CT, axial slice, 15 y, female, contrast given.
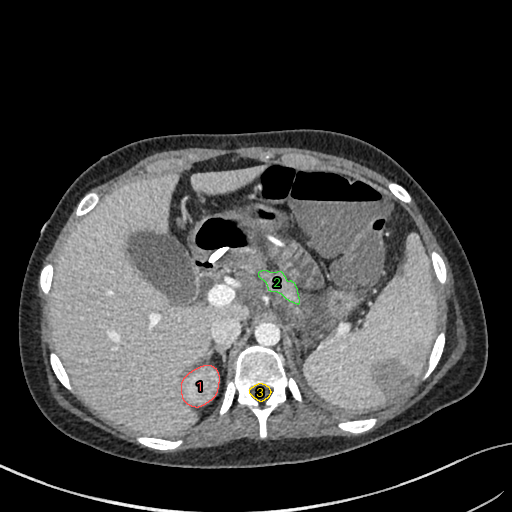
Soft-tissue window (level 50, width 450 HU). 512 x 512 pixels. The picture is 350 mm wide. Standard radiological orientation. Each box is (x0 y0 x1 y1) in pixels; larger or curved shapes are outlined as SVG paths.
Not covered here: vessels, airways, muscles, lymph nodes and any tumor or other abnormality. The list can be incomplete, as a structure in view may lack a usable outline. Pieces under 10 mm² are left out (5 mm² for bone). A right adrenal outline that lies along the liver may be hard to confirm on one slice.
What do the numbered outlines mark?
1: right kidney
2: pancreas
3: vertebral canal
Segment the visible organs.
| Label | Position |
|---|---|
| Liver | outline M165 175L177 176L168 205L167 229L137 227L126 232L122 238L126 261L173 306H224L238 302L249 311L246 320L219 317L211 324V341L205 358L182 376L178 386L181 401L194 408L198 418L171 439L118 429L92 412L76 395L52 347L49 332L53 273L60 250L72 231L115 189L137 180Z; outline M256 166H265V168L243 186L227 193L203 194L198 192L192 185L191 177L193 174L236 170Z; area 132.4 cm² |
| Gallbladder | outline M137 229H151L169 234L186 251L193 263L198 282V294L192 302L184 305L170 303L134 269L126 256L123 244L126 235Z; area 17.8 cm² |
| Right kidney | outline M203 365H211L216 368L219 375L218 388L215 396L211 400L201 406L195 407L187 404L183 400L181 394V382L189 372Z; area 6.0 cm² |
| Stomach | outline M254 203L276 208L287 216L285 228L262 232L256 237L266 258V263L261 269L256 271L239 269L190 250L188 235L202 217Z; outline M329 287L339 291L366 289L368 293L364 300L349 315L344 319L339 320L333 315L328 306L327 289Z; area 24.9 cm² |
| Duodenum | outline M191 254L219 262L225 265L227 269L221 277L200 275L197 271Z; area 2.5 cm² |
| Right adrenal | outline M215 344L225 352L226 363L222 371V358L216 350L212 353L209 362L206 363L209 350Z; area 1.0 cm² |
| Vertebral canal | outline M258 383L265 384L269 387L271 391L269 396L262 401L257 400L249 393V389Z |
| Pancreas | outline M261 270H267L270 272L281 271L288 281L291 280L294 282L297 288L299 303L297 304L289 301L276 291L268 290L266 283L258 276V272Z; area 3.6 cm² |
| Small bowel | outline M284 230L296 239L315 261L325 280L326 284L323 288L319 290L304 289L293 279H288L281 269L269 261L259 243L258 236L260 234H270Z; area 10.4 cm² |
| Large bowel | outline M274 162L358 178L394 202L382 238L383 269L375 285L347 289L334 283L330 276L331 264L317 253L296 224L288 204L268 201L260 194V178Z; area 46.7 cm² |
| Spleen | outline M412 231L421 240L429 257L437 294V322L427 361L413 386L391 401L366 409L334 405L310 387L303 374V364L332 331L340 337L363 325L373 303L400 266L406 252L407 236Z; area 58.5 cm² |
| Bone | outline M48 265L52 267L53 273L50 282V288L46 293L40 285V276L42 270Z; outline M52 354H55L59 359L67 375L70 388H67L59 380L54 372L50 360Z; outline M89 194H95L97 196V202L86 213L77 215L76 211L80 202Z; outline M141 437L167 440L171 442H176L180 440L181 442L178 446L172 449L161 450L144 445L138 440Z; outline M252 346L269 349L281 357L285 377L288 381L291 378L295 382L301 399H296L290 388L287 385L285 386L284 401L277 404L266 418V435L264 437L260 436L258 418L252 410L255 407L241 404L238 401L239 392L237 388L227 410L222 414L220 413L228 384L235 380L237 359L244 350Z with a hole M259 382L271 385L274 388L266 402L269 407L263 410L255 407L257 402L248 391L251 385Z; outline M368 419H374L375 422L369 429L362 432L354 433L344 430L339 426L341 423L348 421Z; outline M390 184H396L402 187L408 194L410 200L403 201L395 196L389 188Z; outline M440 334H443L444 337V344L441 355L434 368L425 377L429 368V359L435 341Z; outline M433 252H435L442 259L446 269V278L445 281L442 283L438 279L433 266L431 257Z |
| Body surface (skin) | outline M277 130H325L362 140L393 159L435 204L461 245L483 307L487 359L477 385L463 398L397 433L352 451L303 463L217 469L168 467L116 457L65 434L44 415L30 392L22 368L18 339V312L26 269L42 228L63 195L90 166L133 142L174 134H245Z |